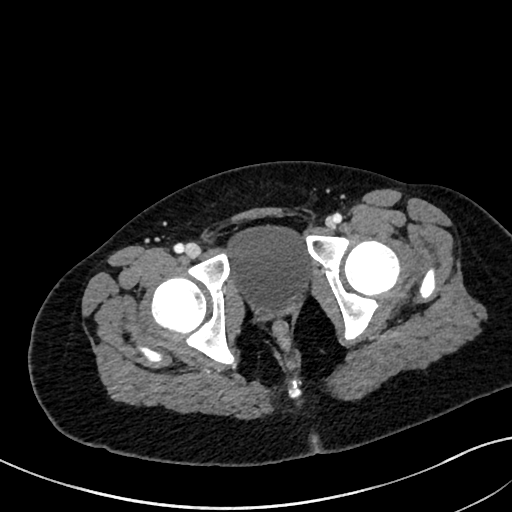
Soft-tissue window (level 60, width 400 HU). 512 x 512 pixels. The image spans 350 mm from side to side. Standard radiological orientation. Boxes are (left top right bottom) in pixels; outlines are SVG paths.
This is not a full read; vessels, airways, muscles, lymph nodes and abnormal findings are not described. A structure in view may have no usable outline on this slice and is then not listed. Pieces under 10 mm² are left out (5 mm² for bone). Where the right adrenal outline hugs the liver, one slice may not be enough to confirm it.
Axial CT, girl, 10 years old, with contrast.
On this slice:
[{"structure": "right femoral head", "location": ["outline M138 346L155 350L160 353L163 356V358L158 362L150 361L138 350Z", "(151 278 205 333)"]},
{"structure": "urinary bladder", "location": ["outline M255 226L289 228L304 240L307 248L310 265L307 286L293 304L272 313L259 311L248 302L238 284L227 250V242L234 234Z"]},
{"structure": "rectum", "location": ["(272 319 289 351)"]},
{"structure": "left femoral head", "location": ["(345 241 399 294)", "(421 268 434 296)"]},
{"structure": "other bones", "location": ["outline M219 254L226 256L229 266L228 276L221 284L220 289L223 296L225 339L227 348L233 357L231 363L216 361L189 345L186 341L208 322L213 314V301L210 291L203 282L191 275L188 270Z", "(291 382 299 396)", "outline M309 235L345 238L348 241L338 266V276L342 287L347 293L372 299L377 304L363 331L354 338L347 339L345 337V324L342 312L326 276V270H331L314 259L309 253L306 242V238Z"]},
{"structure": "outer skin contour", "location": ["outline M284 160L338 164L402 182L443 186L474 201L510 230L511 387L360 449L327 452L247 469L149 463L85 447L60 432L40 406L28 369L32 327L56 283L126 223L169 194L226 170Z"]}]